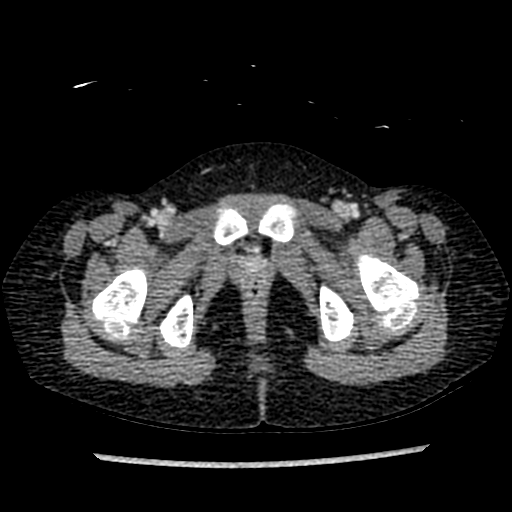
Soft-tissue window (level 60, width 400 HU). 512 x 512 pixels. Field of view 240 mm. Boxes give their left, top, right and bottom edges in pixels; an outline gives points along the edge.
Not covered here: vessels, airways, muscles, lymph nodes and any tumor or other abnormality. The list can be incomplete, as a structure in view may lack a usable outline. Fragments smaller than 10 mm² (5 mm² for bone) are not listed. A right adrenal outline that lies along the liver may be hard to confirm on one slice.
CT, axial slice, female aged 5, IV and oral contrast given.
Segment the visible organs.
[{"structure": "rectum", "location": ["left=244, top=275, right=263, bottom=319"], "area": "about 1.5 cm² on this slice"},
{"structure": "right proximal femur", "location": ["left=94, top=270, right=145, bottom=336"], "area": "about 5.1 cm² on this slice"},
{"structure": "left proximal femur", "location": ["left=359, top=257, right=417, bottom=321"], "area": "about 5.3 cm² on this slice"},
{"structure": "other bones", "location": ["left=159, top=296, right=193, bottom=348", "left=214, top=209, right=247, bottom=244", "left=258, top=204, right=293, bottom=241", "left=319, top=287, right=353, bottom=341", "left=378, top=307, right=417, bottom=332"]},
{"structure": "outer skin contour", "location": ["outline (258, 141) (296, 146) (373, 184) (416, 184) (434, 188) (460, 204) (485, 236) (510, 282) (510, 300) (485, 361) (467, 376) (410, 409) (362, 423) (311, 431) (271, 426) (197, 429) (159, 424) (105, 411) (41, 385) (21, 356) (1, 301) (1, 276) (39, 219) (55, 204) (78, 192) (92, 189) (139, 190) (209, 150)"]}]